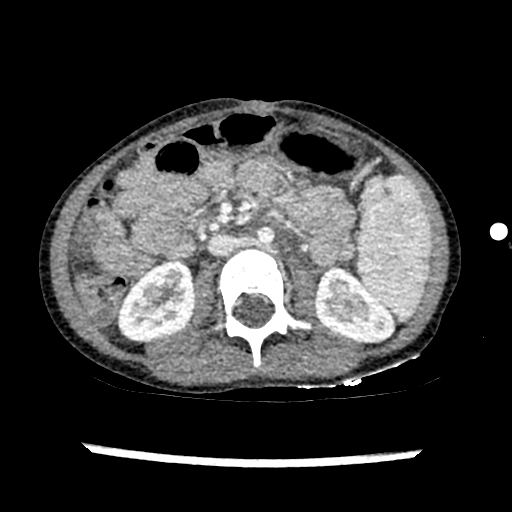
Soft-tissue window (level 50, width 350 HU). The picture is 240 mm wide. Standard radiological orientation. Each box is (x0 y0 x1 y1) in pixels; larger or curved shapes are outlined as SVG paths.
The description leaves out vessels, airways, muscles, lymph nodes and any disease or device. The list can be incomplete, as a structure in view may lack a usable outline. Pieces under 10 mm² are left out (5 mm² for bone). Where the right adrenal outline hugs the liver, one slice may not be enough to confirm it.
Axial CT image, 6 y, girl, with intravenous contrast.
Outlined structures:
Large intestine: outline M106 177L114 179L116 193L113 197H105V209L93 215L96 224V234L92 242V260L89 263L77 264L73 262L70 257V239L72 231L86 199L98 192L97 188L99 183Z; (74 271 129 326); (137 139 160 154); outline M235 111L275 114L281 121L267 146L250 157L240 161H228L214 157L208 155L194 141L178 135L196 123L212 120Z
Small intestine: outline M170 138L188 140L206 156L233 164L266 152L301 176L340 187L357 215L353 230L355 254L329 267L318 265L310 255L308 240L290 220L249 194L224 187L206 199L195 212L192 229L196 248L189 255L161 259L134 281L121 272L100 268L94 258V241L99 231L96 216L107 209L108 198L117 197L116 173L132 164L138 156L157 150Z
Right kidney: outline M171 260L182 262L191 273L194 307L187 325L179 332L155 341L141 342L129 339L118 327V312L124 298L147 272Z
Stomach: outline M295 123L321 128L359 146L364 151V161L356 176L348 181L322 180L301 173L279 160L271 151L270 144L278 131Z
Left kidney: outline M334 267L343 268L352 274L391 314L394 331L389 337L378 343L357 341L332 331L318 319L315 309L318 285L324 273Z
Spleen: outline M394 172L408 177L417 188L431 233V255L423 294L417 309L405 321L398 320L366 287L357 270L364 196L373 180Z
Bones: outline M245 250H258L274 260L283 285V307L294 320L305 325H289L282 333L273 331L268 334L261 342L257 364L254 362L249 342L241 336L230 335L227 331L228 313L220 289V278L225 265L231 258Z with a hole M242 292L263 293L274 303L275 312L262 327L248 328L229 313L234 301Z
Skin surface: outline M214 99L245 102L293 100L329 108L394 143L435 181L455 220L460 266L457 282L439 325L416 356L360 380L347 379L342 384L305 383L225 393H178L116 374L87 358L62 335L46 307L39 275L40 243L58 199L91 163L135 130L178 108Z